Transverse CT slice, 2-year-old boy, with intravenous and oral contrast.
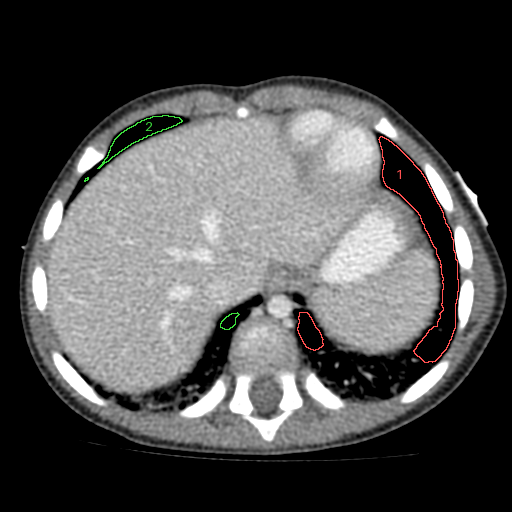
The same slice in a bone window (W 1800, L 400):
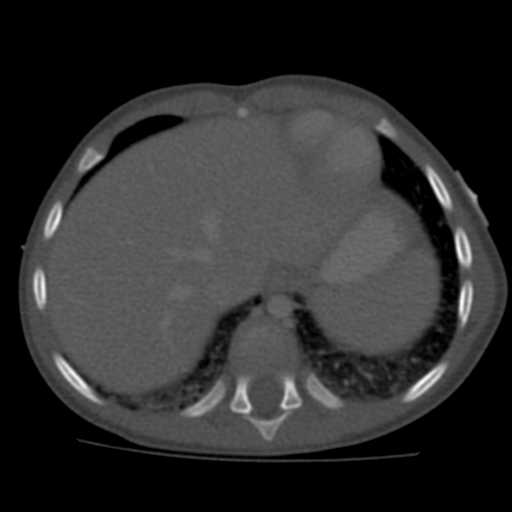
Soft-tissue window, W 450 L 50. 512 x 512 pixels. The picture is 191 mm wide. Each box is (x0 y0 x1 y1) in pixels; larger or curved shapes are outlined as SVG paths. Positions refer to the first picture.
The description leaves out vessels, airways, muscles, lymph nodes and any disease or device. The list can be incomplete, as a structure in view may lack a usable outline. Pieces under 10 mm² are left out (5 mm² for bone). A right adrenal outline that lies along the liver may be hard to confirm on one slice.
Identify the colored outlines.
1: left lung
2: right lung
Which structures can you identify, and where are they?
[{"structure": "spinal canal", "location": ["(248 374 283 411)"]},
{"structure": "right lung", "location": ["outline M162 115L179 117L182 121L176 125L148 135L132 143L105 162L99 168H97L107 156L114 139L121 132L141 120L152 116Z", "(220 312 239 329)"]},
{"structure": "left lung", "location": ["(297 312 323 350)", "outline M380 136L396 145L421 171L443 212L453 239L458 279L455 328L446 349L432 362H424L413 350L428 330L437 325L439 313L443 309L441 265L418 213L383 181L384 161L378 139Z"]},
{"structure": "heart", "location": ["outline M303 107L320 108L353 118L370 130L377 145L379 170L366 192L341 202L327 200L316 192L285 138L287 118Z"]},
{"structure": "esophagus", "location": ["(264 263 296 292)"]},
{"structure": "liver", "location": ["outline M266 114L283 119L285 145L310 188L322 200L342 204L361 198L376 187L378 194L362 205L308 264L299 267L285 260L270 263L264 271L259 291L215 317L195 362L178 379L134 394L111 389L94 380L71 360L61 346L49 312V256L70 206L106 167L143 142L205 118H252Z"]},
{"structure": "spleen", "location": ["outline M414 247L428 250L438 271L437 304L424 329L407 343L383 354L354 351L329 337L312 311L310 295L366 286L382 277Z"]},
{"structure": "stomach", "location": ["outline M375 198H387L406 213L416 232L410 247L385 272L362 285L339 290H306L299 287V271L314 263Z"]},
{"structure": "skeleton", "location": ["(32 266 47 310)", "(43 200 62 240)", "outline M54 353L59 354L70 365L91 388L95 395L103 402V404H98L89 400L70 385L56 367L53 358Z", "(77 147 103 172)", "(181 380 225 417)", "outline M285 373L293 375L294 383L302 404L294 409L279 425L272 439L267 440L263 438L258 429L248 419L241 413L233 412L229 405L236 390L238 377L246 375L250 377L247 393L252 405V410L249 415L253 418L262 420H271L281 415L284 411L279 406L283 396L280 376Z", "(238 109 246 115)", "(306 374 343 409)", "(375 118 396 137)", "(402 361 447 402)", "(425 164 452 211)", "(454 226 472 269)", "(458 280 473 327)"]},
{"structure": "outer skin contour", "location": ["outline M279 76H316L345 82L377 96L402 115L474 194L510 275V303L472 369L447 397L409 423L361 443L310 453L232 456L159 449L110 433L79 415L55 393L39 371L26 342L20 312V269L25 243L38 209L84 138L134 100L175 86L242 84Z"]}]